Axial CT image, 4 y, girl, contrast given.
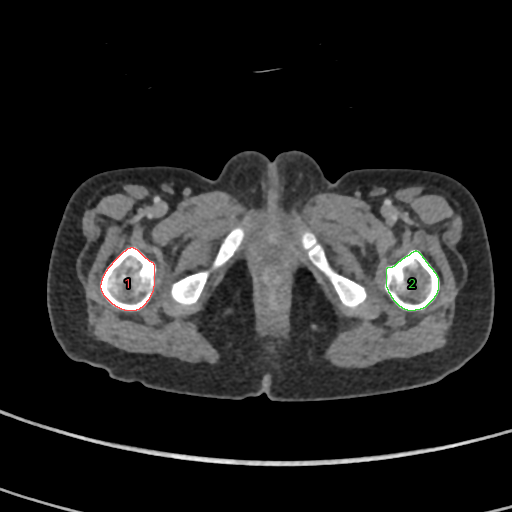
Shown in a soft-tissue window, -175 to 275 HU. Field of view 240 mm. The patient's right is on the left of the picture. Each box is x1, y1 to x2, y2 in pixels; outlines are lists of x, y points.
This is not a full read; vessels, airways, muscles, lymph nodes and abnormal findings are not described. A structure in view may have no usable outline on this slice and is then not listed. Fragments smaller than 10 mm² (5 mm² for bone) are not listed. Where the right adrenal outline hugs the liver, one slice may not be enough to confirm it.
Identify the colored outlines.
1: upper right femur
2: upper left femur
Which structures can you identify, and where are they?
Upper right femur: outline [130, 247, 137, 249, 154, 264, 153, 291, 146, 303, 136, 310, 124, 310, 115, 306, 103, 295, 100, 288, 102, 277, 107, 268, 123, 251]. Upper left femur: x1=386 y1=250 x2=438 y2=310. The remaining bones are at x1=172 y1=272 x2=207 y2=304; outline [236, 229, 240, 229, 243, 234, 239, 244, 233, 253, 224, 262, 219, 265, 215, 265, 216, 259, 222, 245, 227, 237]; outline [305, 234, 310, 234, 314, 238, 315, 243, 322, 250, 327, 265, 332, 272, 350, 280, 363, 288, 365, 292, 365, 297, 361, 302, 355, 306, 349, 306, 341, 300, 330, 277, 311, 259, 303, 243, 303, 237]. Body surface (skin) at outline [246, 152, 298, 152, 331, 175, 373, 168, 417, 169, 445, 175, 462, 185, 480, 210, 494, 276, 491, 328, 475, 355, 449, 375, 423, 387, 337, 401, 277, 401, 259, 397, 213, 399, 180, 395, 116, 379, 70, 357, 53, 332, 46, 290, 54, 239, 75, 191, 98, 174, 129, 167, 169, 166, 212, 174, 235, 156].